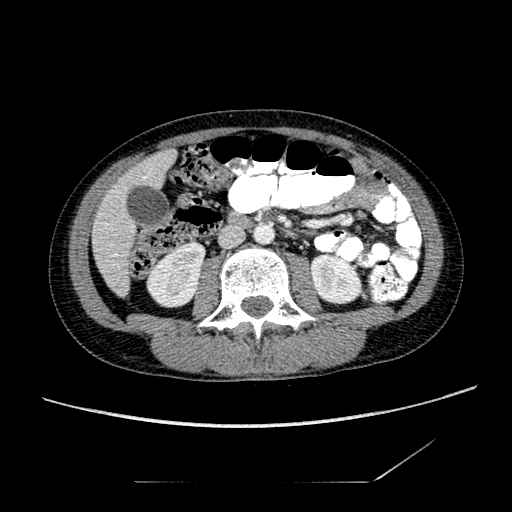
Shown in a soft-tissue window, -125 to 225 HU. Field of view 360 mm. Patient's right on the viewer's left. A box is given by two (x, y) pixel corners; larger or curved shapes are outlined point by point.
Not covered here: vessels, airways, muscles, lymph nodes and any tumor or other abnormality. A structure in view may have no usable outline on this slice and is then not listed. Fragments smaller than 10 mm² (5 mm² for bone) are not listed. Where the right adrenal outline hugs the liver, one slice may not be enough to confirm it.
Transverse CT slice, 14-year-old boy, with intravenous and oral contrast.
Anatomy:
- Liver: outline (168, 148) (175, 149) (177, 153) (161, 187) (158, 189) (152, 185) (136, 184) (125, 195) (126, 211) (135, 222) (135, 234) (125, 259) (129, 289) (125, 296) (120, 296) (107, 284) (94, 260) (91, 243) (94, 219) (106, 193) (123, 173) (139, 161)
- Gallbladder: (126, 186)-(168, 225)
- Small bowel: outline (258, 133) (304, 138) (340, 148) (386, 176) (410, 205) (421, 232) (418, 269) (412, 279) (406, 281) (389, 258) (379, 259) (363, 269) (340, 255) (314, 247) (312, 241) (318, 235) (343, 228) (367, 246) (379, 241) (387, 244) (393, 252) (398, 251) (401, 245) (395, 236) (396, 223) (382, 222) (363, 208) (348, 207) (312, 214) (266, 204) (251, 213) (236, 210) (228, 201) (234, 172) (215, 158) (209, 144) (229, 135)
- Large bowel: outline (196, 143) (205, 143) (213, 158) (232, 176) (222, 192) (205, 193) (202, 196) (223, 208) (221, 226) (208, 240) (189, 238) (159, 253) (144, 278) (133, 278) (129, 272) (129, 258) (138, 227) (155, 227) (167, 218) (181, 191) (169, 174) (179, 163) (183, 149); (361, 261)-(407, 304)
- Right kidney: outline (189, 242) (201, 244) (205, 251) (193, 295) (182, 305) (174, 307) (160, 305) (148, 289) (148, 276) (152, 269) (167, 254)
- Left kidney: (311, 254)-(360, 303)
- Bone: outline (252, 248) (270, 251) (282, 261) (291, 299) (313, 319) (304, 320) (296, 327) (265, 320) (259, 337) (256, 336) (253, 324) (248, 321) (240, 322) (233, 328) (219, 329) (200, 325) (217, 309) (222, 299) (220, 276) (224, 263) (234, 254) with a hole (250, 295) (267, 296) (273, 302) (273, 307) (259, 319) (249, 316) (241, 309) (240, 303)
- Body surface (skin): outline (264, 108) (311, 112) (357, 126) (393, 146) (429, 178) (453, 216) (463, 253) (461, 288) (446, 322) (422, 347) (394, 361) (302, 379) (230, 383) (187, 381) (125, 371) (95, 358) (74, 339) (60, 319) (48, 279) (54, 228) (75, 187) (107, 154) (155, 126) (206, 112)